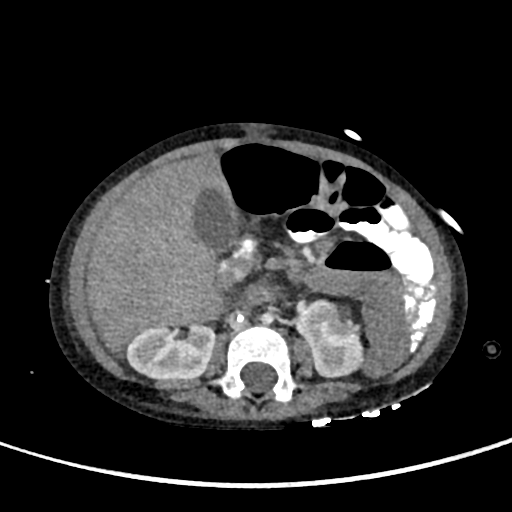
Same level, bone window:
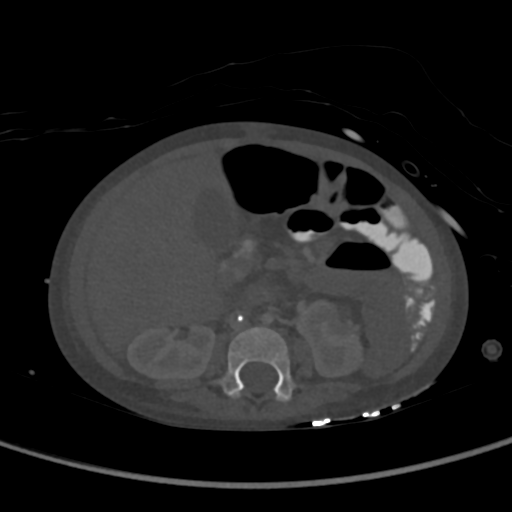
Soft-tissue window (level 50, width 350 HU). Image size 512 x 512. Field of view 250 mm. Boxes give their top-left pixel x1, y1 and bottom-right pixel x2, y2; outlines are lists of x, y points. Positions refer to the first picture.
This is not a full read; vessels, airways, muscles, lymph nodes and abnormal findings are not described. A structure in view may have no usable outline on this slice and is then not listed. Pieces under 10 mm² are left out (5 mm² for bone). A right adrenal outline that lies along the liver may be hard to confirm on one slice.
Axial CT, boy, 2 years old, contrast given.
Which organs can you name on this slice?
Liver, gallbladder, duodenum, small intestine, large intestine, right kidney and left kidney.
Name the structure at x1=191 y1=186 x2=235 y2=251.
Gallbladder.
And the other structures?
Liver: outline [204, 154, 214, 156, 218, 175, 227, 191, 212, 183, 200, 186, 190, 199, 188, 224, 194, 242, 215, 262, 215, 292, 223, 301, 221, 314, 208, 322, 153, 325, 128, 341, 122, 357, 115, 356, 100, 339, 87, 299, 88, 261, 96, 234, 114, 203, 146, 175, 162, 166]
Duodenum: x1=245 y1=279 x2=277 y2=306
Small intestine: outline [340, 177, 341, 196, 350, 207, 372, 208, 387, 192, 390, 194, 412, 220, 430, 250, 435, 274, 435, 310, 427, 333, 412, 355, 408, 351, 404, 327, 405, 289, 389, 253, 377, 243, 347, 231, 334, 231, 317, 241, 298, 243, 282, 225, 286, 215, 316, 201, 322, 178, 332, 185]
Large intestine: x1=217 y1=233 x2=259 y2=289; outline [243, 142, 264, 142, 300, 152, 319, 163, 332, 159, 367, 170, 383, 183, 385, 192, 375, 205, 349, 205, 343, 196, 343, 177, 340, 175, 335, 182, 328, 183, 322, 176, 311, 204, 273, 217, 251, 215, 234, 203, 218, 165, 218, 157, 225, 149]; outline [341, 240, 368, 241, 383, 249, 402, 286, 406, 358, 400, 366, 377, 378, 363, 373, 370, 342, 365, 335, 362, 302, 317, 292, 305, 283, 297, 287, 287, 276, 292, 267, 305, 271, 312, 269]
Right kidney: outline [198, 326, 208, 328, 214, 335, 213, 348, 201, 375, 184, 379, 157, 379, 140, 373, 129, 363, 128, 346, 140, 333, 151, 328, 165, 327, 177, 340, 182, 340, 188, 335, 190, 328]
Left kidney: outline [318, 300, 327, 300, 333, 303, 338, 319, 356, 333, 361, 343, 363, 360, 361, 365, 350, 373, 331, 377, 321, 375, 315, 368, 314, 355, 308, 342, 296, 329, 295, 321, 299, 315]
Skeleton: outline [255, 327, 272, 330, 279, 335, 285, 344, 289, 361, 289, 375, 294, 385, 290, 398, 285, 401, 276, 398, 273, 388, 277, 383, 278, 374, 272, 365, 264, 361, 251, 360, 242, 366, 239, 371, 239, 378, 244, 387, 238, 396, 228, 395, 220, 383, 228, 371, 230, 344, 238, 334]
Outer skin contour: outline [226, 122, 292, 126, 348, 140, 405, 177, 444, 222, 457, 240, 463, 260, 467, 279, 467, 312, 457, 346, 439, 374, 425, 388, 348, 417, 318, 416, 281, 429, 261, 431, 200, 429, 161, 423, 139, 415, 95, 389, 70, 364, 56, 340, 48, 307, 50, 269, 68, 221, 104, 178, 145, 148, 185, 130]